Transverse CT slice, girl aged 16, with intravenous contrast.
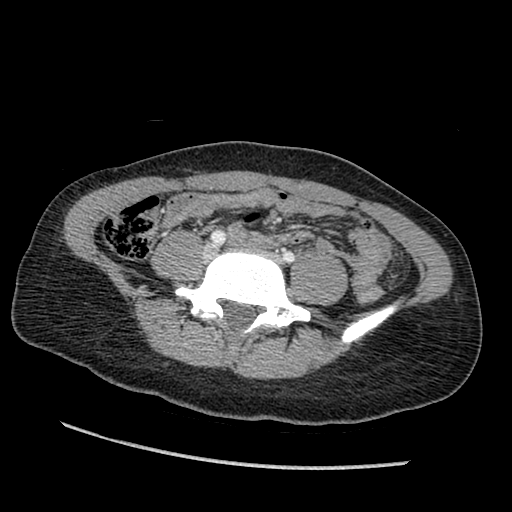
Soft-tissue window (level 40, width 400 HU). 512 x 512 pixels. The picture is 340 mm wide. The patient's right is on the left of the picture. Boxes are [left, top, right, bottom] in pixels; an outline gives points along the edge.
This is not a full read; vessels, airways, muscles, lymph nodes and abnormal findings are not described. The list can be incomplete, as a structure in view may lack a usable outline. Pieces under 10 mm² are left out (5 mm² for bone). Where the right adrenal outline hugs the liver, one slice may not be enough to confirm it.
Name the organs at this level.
Small intestine and large intestine.
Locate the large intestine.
Outline 151,194 155,194 161,199 158,210 157,242 144,261 133,261 124,258 113,252 107,245 102,232 104,218 110,213; outline 318,236 332,244 336,250 356,255 367,260 375,270 377,276 375,283 381,286 383,294 367,303 360,303 354,293 354,286 350,280 354,275 352,266 345,259 318,249 315,246 316,238; [360, 218, 375, 230].
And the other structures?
- Small intestine: outline 265,186 273,186 307,200 347,208 361,215 358,219 333,214 313,218 298,212 283,217 273,206 268,207 262,220 243,226 265,234 305,229 315,235 298,243 265,248 226,245 227,224 242,217 245,210 240,208 218,209 210,217 194,217 178,225 160,227 166,199 174,194 185,191 241,194; outline 355,226 366,232 373,232 376,229 379,229 389,238 391,243 391,257 386,269 380,275 378,275 374,265 366,257 358,252 356,248 356,243 353,240 348,239 347,231
- Skeleton: outline 229,252 260,255 273,263 281,274 288,300 307,310 310,318 307,321 295,319 279,327 260,324 246,331 267,308 227,298 216,299 222,309 221,317 217,314 214,317 202,317 204,312 201,309 192,313 192,301 184,295 178,295 176,290 181,287 191,290 198,288 210,263; outline 390,307 393,308 392,311 375,326 348,342 345,342 343,340 342,336 344,332 351,325 361,319
- Outer skin contour: outline 230,140 310,148 348,160 425,208 453,233 471,266 482,327 479,355 458,389 430,405 366,423 300,427 277,421 237,421 203,415 152,395 122,389 83,367 27,343 17,334 12,324 11,307 18,268 40,217 57,194 72,182 98,170 180,148